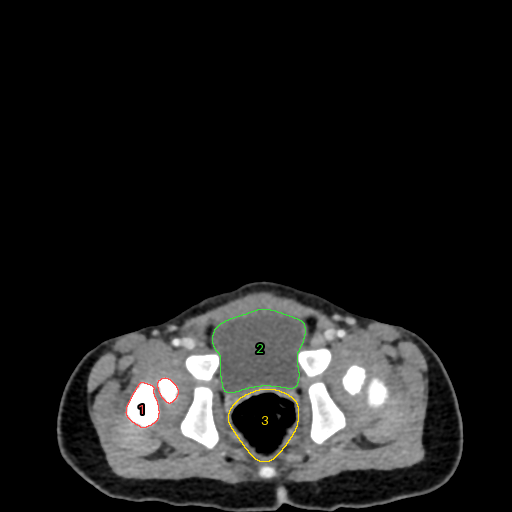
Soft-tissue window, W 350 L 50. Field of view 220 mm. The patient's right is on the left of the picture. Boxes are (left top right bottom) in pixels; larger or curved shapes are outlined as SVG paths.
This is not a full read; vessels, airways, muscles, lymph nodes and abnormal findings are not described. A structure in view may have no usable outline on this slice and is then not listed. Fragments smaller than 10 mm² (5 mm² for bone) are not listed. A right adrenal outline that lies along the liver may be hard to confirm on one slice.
Axial CT, female under 2 years old, with contrast.
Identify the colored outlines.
1: right femoral head
2: urinary bladder
3: rectum
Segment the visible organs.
| Structure | Location |
|---|---|
| Right femoral head | (125 382 159 427); (157 377 178 403); about 2.9 cm² on this slice |
| Urinary bladder | outline M257 309L275 310L304 323L305 334L297 353V385L293 388L262 385L226 392L221 382L220 356L212 343L214 329L225 320Z; about 11.5 cm² on this slice |
| Rectum | outline M259 389H275L284 392L291 396L298 406L295 431L282 450L269 461L255 459L228 422V413L232 405L245 394Z; about 7.0 cm² on this slice |
| Left femoral head | (342 365 366 395); (366 377 387 409); about 2.1 cm² on this slice |
| Other bones | (181 387 218 448); (186 354 218 380); (298 349 330 376); (309 383 345 443) |
| Outer skin contour | outline M254 282L286 284L357 314L399 326L418 336L437 355L455 391L463 428L459 461L442 485L424 495L370 507L321 511L282 505L274 511H226L194 505L176 506L160 501H122L98 490L74 471L60 451L56 420L62 393L78 363L93 348L111 338L156 324L201 300Z |